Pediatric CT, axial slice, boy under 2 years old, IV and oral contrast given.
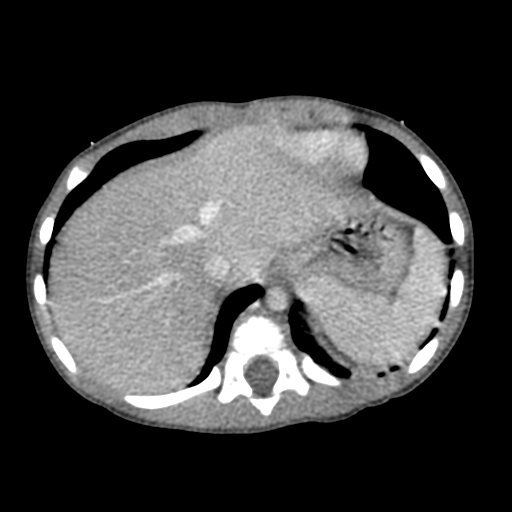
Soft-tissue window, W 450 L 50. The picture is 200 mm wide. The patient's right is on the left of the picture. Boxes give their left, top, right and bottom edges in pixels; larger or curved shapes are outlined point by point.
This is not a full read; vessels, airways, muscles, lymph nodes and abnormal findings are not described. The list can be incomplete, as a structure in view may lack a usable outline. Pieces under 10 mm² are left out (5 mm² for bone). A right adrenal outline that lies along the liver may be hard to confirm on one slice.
Structures:
The liver is at outline (233, 125) (264, 128) (275, 146) (305, 169) (323, 162) (332, 163) (364, 194) (366, 205) (324, 227) (310, 239) (299, 243) (281, 242) (265, 263) (224, 285) (213, 300) (198, 365) (185, 382) (165, 391) (121, 391) (83, 370) (62, 340) (52, 304) (52, 271) (58, 241) (80, 210) (107, 187) (130, 176) (183, 160). Right lung: outline (188, 133) (195, 133) (196, 135) (181, 147) (143, 159) (118, 171) (77, 205) (59, 228) (55, 229) (58, 213) (68, 195) (91, 174) (96, 165) (108, 153) (131, 142) (166, 140); outline (255, 284) (261, 289) (261, 292) (246, 305) (232, 321) (227, 337) (227, 344) (223, 354) (220, 359) (212, 365) (209, 372) (202, 379) (200, 379) (199, 376) (202, 373) (202, 370) (212, 350) (216, 322) (222, 306) (227, 298) (237, 290). The vertebral canal is at left=244, top=355, right=278, bottom=392. The esophagus is at left=273, top=249, right=302, bottom=278. Left lung: outline (298, 303) (300, 308) (297, 313) (298, 318) (302, 323) (302, 326) (305, 328) (305, 331) (313, 338) (315, 343) (327, 356) (327, 359) (321, 363) (316, 361) (307, 352) (301, 350) (296, 345) (292, 337) (292, 331) (289, 321) (290, 311) (292, 307); outline (359, 126) (387, 134) (401, 143) (417, 160) (445, 205) (451, 236) (448, 242) (443, 241) (424, 222) (386, 203) (365, 186) (364, 172) (370, 150) (366, 134). The heart is at left=295, top=128, right=367, bottom=177. Stomach at outline (366, 211) (386, 214) (410, 229) (415, 252) (393, 297) (351, 285) (334, 271) (307, 272) (297, 252) (302, 244) (311, 242) (332, 225). Spleen at outline (414, 226) (425, 229) (443, 247) (445, 287) (437, 313) (421, 341) (402, 356) (381, 364) (355, 361) (327, 335) (319, 315) (302, 292) (304, 282) (309, 276) (331, 273) (350, 287) (384, 298) (396, 298) (416, 255). The bone is at left=34, top=275, right=46, bottom=306; left=39, top=217, right=53, bottom=243; left=51, top=337, right=76, bottom=372; left=67, top=167, right=86, bottom=189; outline (214, 367) (219, 370) (219, 384) (210, 390) (195, 395) (182, 402) (165, 407) (151, 409) (135, 406) (124, 398) (127, 395) (162, 395) (196, 386) (209, 376); outline (253, 316) (261, 316) (278, 327) (283, 337) (280, 349) (288, 350) (295, 358) (297, 369) (309, 386) (304, 395) (293, 389) (281, 391) (278, 400) (267, 415) (243, 394) (238, 394) (225, 403) (218, 399) (224, 384) (226, 363) (230, 353) (235, 350) (233, 341) (236, 330) with a hole (261, 353) (269, 355) (278, 363) (279, 375) (273, 387) (274, 394) (270, 398) (256, 399) (250, 396) (252, 391) (243, 377) (243, 366) (251, 357); left=302, top=356, right=339, bottom=385; left=408, top=339, right=437, bottom=373; left=420, top=155, right=445, bottom=188; left=450, top=212, right=464, bottom=244; left=450, top=270, right=463, bottom=306. Body surface (skin) at outline (281, 95) (330, 98) (383, 116) (417, 139) (453, 180) (471, 227) (473, 282) (467, 316) (449, 352) (425, 380) (399, 397) (342, 419) (255, 433) (213, 434) (154, 427) (120, 417) (88, 400) (61, 377) (48, 358) (34, 327) (27, 296) (32, 232) (58, 180) (81, 154) (154, 113) (193, 102) (241, 101).